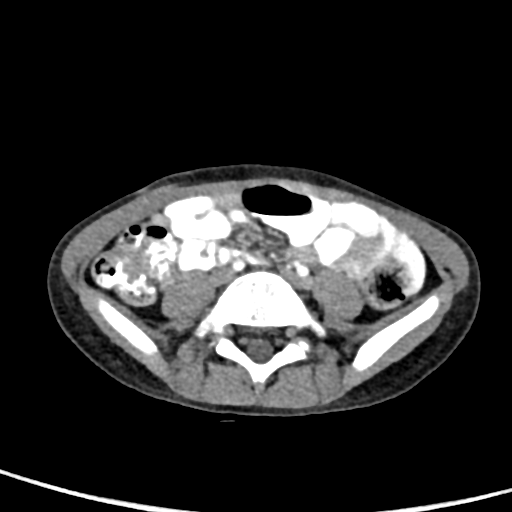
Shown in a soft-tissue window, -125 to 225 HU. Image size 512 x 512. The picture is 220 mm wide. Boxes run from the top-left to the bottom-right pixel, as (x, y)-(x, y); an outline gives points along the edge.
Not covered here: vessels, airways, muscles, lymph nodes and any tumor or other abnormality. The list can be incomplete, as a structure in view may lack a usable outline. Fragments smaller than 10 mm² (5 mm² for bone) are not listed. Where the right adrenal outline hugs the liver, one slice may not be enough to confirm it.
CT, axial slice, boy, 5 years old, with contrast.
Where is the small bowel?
Outline (266, 182) (285, 184) (335, 202) (358, 202) (382, 215) (419, 247) (425, 263) (421, 287) (410, 294) (408, 275) (388, 263) (367, 272) (358, 286) (330, 267) (306, 265) (296, 260) (290, 253) (284, 233) (254, 221) (225, 241) (270, 261) (270, 265) (252, 264) (237, 256) (210, 270) (192, 271) (178, 267) (178, 241) (170, 229) (170, 220) (162, 210) (167, 204) (182, 198).
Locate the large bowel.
Outline (155, 213) (168, 220) (169, 231) (177, 244) (175, 270) (171, 277) (156, 284) (157, 294) (151, 304) (131, 306) (121, 301) (112, 289) (94, 282) (90, 276) (90, 265) (98, 254) (114, 245) (126, 226) (146, 220); outline (383, 266) (393, 267) (405, 274) (408, 280) (408, 296) (402, 303) (395, 307) (377, 309) (371, 306) (364, 297) (361, 291) (361, 284) (369, 273).
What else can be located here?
- Bone: outline (101, 300) (109, 304) (141, 330) (153, 343) (156, 348) (155, 351) (151, 353) (146, 353) (135, 346) (121, 334) (105, 318) (100, 311) (99, 303); outline (255, 272) (274, 274) (286, 282) (323, 332) (319, 332) (309, 323) (301, 326) (227, 323) (220, 332) (215, 331) (210, 324) (208, 329) (199, 335) (202, 322) (227, 288) (237, 278); outline (222, 338) (229, 340) (256, 364) (267, 363) (277, 353) (282, 351) (291, 343) (297, 344) (302, 341) (307, 345) (307, 349) (304, 351) (305, 357) (279, 366) (262, 382) (254, 381) (249, 371) (243, 365) (231, 358) (219, 354) (216, 351) (216, 346); outline (432, 296) (437, 298) (437, 307) (427, 319) (401, 336) (367, 367) (359, 370) (353, 365) (358, 351) (370, 338) (412, 312)
- Body surface (skin): outline (228, 164) (292, 166) (324, 172) (389, 198) (454, 231) (471, 249) (480, 278) (475, 317) (459, 346) (431, 374) (396, 397) (366, 407) (304, 416) (228, 415) (203, 411) (145, 395) (102, 371) (70, 342) (52, 310) (47, 276) (56, 246) (81, 220) (146, 184) (185, 170)